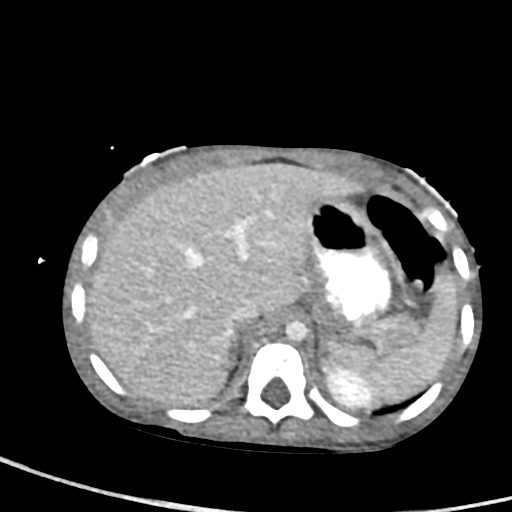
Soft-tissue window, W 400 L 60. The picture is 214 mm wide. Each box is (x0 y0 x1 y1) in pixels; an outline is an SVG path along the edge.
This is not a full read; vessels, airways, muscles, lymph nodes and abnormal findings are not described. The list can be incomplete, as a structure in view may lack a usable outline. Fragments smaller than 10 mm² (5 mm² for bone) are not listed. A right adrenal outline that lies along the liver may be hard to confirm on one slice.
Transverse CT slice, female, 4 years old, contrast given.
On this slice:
| Label | Position |
|---|---|
| Vertebral canal | (262 381 289 406) |
| Liver | outline M264 163L290 164L338 174L365 189L348 197L321 196L306 209L304 251L307 291L284 309L240 319L234 324L228 353V375L211 400L202 407L172 406L132 392L102 359L88 327L89 283L108 236L132 206L165 184L207 170Z |
| Spleen | outline M446 270L453 274L458 308L455 337L449 354L429 385L406 399L386 404L378 386L366 372L381 358L407 348L418 340L438 281Z |
| Stomach | outline M325 197L341 200L362 218L391 271L393 300L390 308L381 318L358 327H347L332 318L318 302L310 282L307 212L317 200Z |
| Pancreas | outline M398 312H404L411 316L419 327L417 337L407 345L379 356L362 372L328 356L326 318L344 329L354 331L371 326Z |
| Large bowel | outline M375 187L391 192L412 205L436 230L449 252L450 260L440 272L425 303H419L402 292L384 246L358 206L359 200Z |
| Right adrenal | (230 330 240 367) |
| Left adrenal | (317 323 325 358) |
| Left kidney | (319 359 381 411) |
| Bone | (71 284 85 321); (82 235 97 265); outline M92 354L97 356L102 361L124 393H118L114 391L98 375L91 362L90 356Z; (168 409 210 422); outline M268 343L290 345L299 354L305 378L303 395L313 412L307 419L285 415L273 422L264 415H253L245 407L249 389L248 377L253 359L258 350Z with a hole M275 375L282 378L291 394L290 400L278 410L271 408L259 397L262 388Z; outline M314 387L325 401L340 411L357 419V423L351 426H340L334 423L320 406L310 397V391Z; outline M436 383H439L441 385L435 399L417 415L408 419L401 420L400 416L403 412Z; (423 209 447 231); (453 248 470 279); (461 304 473 345) |
| Body surface (skin) | outline M206 144L327 147L375 156L394 163L421 181L459 220L479 269L481 334L463 383L431 423L385 449L329 453L195 439L128 421L106 409L91 394L74 367L62 322L63 281L75 240L91 212L112 187L165 155L191 145Z |